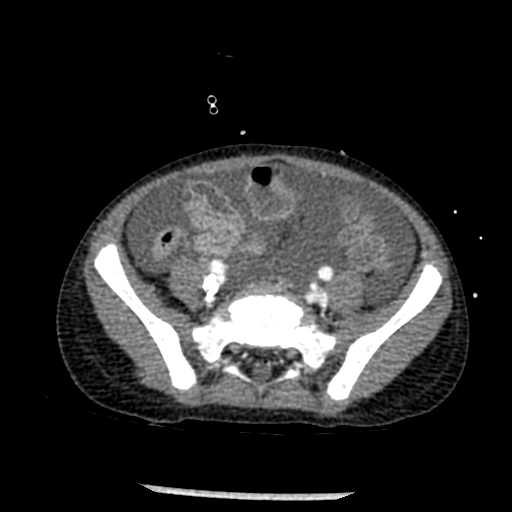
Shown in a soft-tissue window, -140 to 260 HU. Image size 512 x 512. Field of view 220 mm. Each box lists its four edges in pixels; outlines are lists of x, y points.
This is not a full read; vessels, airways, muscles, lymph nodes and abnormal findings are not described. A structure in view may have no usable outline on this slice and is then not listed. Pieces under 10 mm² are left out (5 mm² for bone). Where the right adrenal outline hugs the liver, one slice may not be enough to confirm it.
Axial CT, boy aged 3, IV contrast given.
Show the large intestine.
At left=246, top=163, right=295, bottom=219; left=253, top=232, right=266, bottom=247; outline (345, 193) (354, 195) (359, 200) (361, 209) (376, 219) (376, 231) (383, 238) (389, 252) (387, 268) (383, 273) (375, 277) (366, 277) (354, 267) (350, 262) (348, 249) (338, 241) (338, 234) (344, 227) (338, 210) (338, 198); 9.4 cm².
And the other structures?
- Small intestine: left=152, top=225, right=188, bottom=260; outline (189, 179) (206, 180) (220, 187) (228, 195) (231, 205) (239, 212) (245, 224) (245, 231) (238, 242) (249, 241) (259, 248) (264, 248) (265, 251) (263, 253) (240, 251) (227, 257) (197, 252) (193, 247) (193, 237) (199, 232) (191, 229) (181, 204) (182, 185); 8.6 cm²
- Bones: outline (109, 244) (116, 247) (119, 262) (128, 283) (142, 304) (157, 318) (168, 323) (177, 334) (181, 353) (195, 376) (195, 382) (187, 389) (180, 389) (172, 384) (170, 372) (163, 356) (144, 323) (110, 287) (96, 268) (95, 259) (101, 249); outline (267, 294) (285, 297) (301, 308) (303, 314) (299, 320) (300, 326) (313, 324) (315, 331) (335, 339) (333, 347) (323, 353) (323, 361) (314, 368) (304, 361) (303, 354) (295, 347) (260, 346) (237, 341) (227, 343) (216, 360) (208, 361) (201, 352) (200, 343) (192, 335) (193, 330) (208, 325) (217, 316) (224, 322) (229, 321) (228, 307) (236, 300) (250, 295); outline (427, 264) (433, 266) (441, 276) (441, 281) (431, 299) (419, 312) (380, 344) (358, 375) (347, 397) (343, 399) (332, 398) (327, 392) (328, 385) (343, 365) (350, 346) (360, 337) (379, 329) (401, 308)
- Skin surface: outline (237, 143) (304, 145) (343, 152) (389, 177) (431, 218) (457, 268) (469, 326) (468, 350) (462, 373) (440, 404) (416, 417) (376, 429) (211, 422) (155, 425) (106, 409) (78, 389) (62, 359) (56, 312) (64, 274) (85, 231) (113, 198) (144, 175) (184, 156)